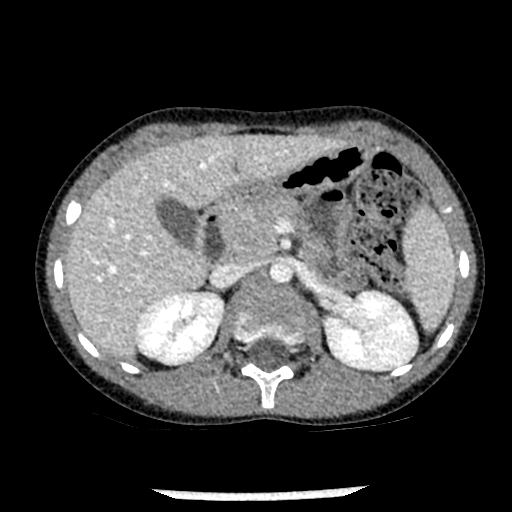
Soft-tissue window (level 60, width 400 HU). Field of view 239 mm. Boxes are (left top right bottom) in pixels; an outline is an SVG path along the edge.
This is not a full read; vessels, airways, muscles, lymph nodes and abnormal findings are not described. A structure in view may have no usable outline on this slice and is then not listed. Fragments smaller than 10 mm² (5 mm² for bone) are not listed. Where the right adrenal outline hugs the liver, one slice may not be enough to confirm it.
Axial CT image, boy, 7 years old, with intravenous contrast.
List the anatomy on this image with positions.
Liver: outline M232 135H317L341 138L347 144L308 157L285 172L231 182L217 198L199 208L189 206L170 191L155 192L151 201L158 225L175 245L199 260L208 273L198 289L162 291L139 308L132 327L134 361L104 351L81 328L70 303L66 283L68 247L87 200L114 171L145 152L193 138Z. The right kidney is at outline M179 291L213 292L222 299L224 310L211 343L192 362L168 365L146 357L138 350L134 338L135 324L141 310L150 300L164 293Z. Gallbladder: outline M159 192H167L171 194L195 213L197 229L194 239V254L177 244L158 221L154 208L153 197Z. Duodenum: (196 206 227 267); (303 246 317 263). Stomach: outline M352 143L365 147L369 152L370 161L360 173L346 183L315 189L301 195L275 194L242 200L224 209L216 205L225 189L236 182L289 173L308 159L345 148Z. Pancreas at outline M276 196L293 198L301 204L304 222L302 228L296 229L290 220L278 217L272 229L277 239V248L272 255L252 261L224 263L230 241L229 225L224 212L241 202Z. Spinal canal: (247 339 288 369). Small intestine: outline M336 187L343 188L352 206V214L347 224L343 261L348 266L364 272L368 279L367 286L356 292H347L320 280L310 269L318 263L319 253L300 237L306 224L305 199L314 192Z. Left kidney at outline M370 289L388 294L400 303L418 335V346L413 356L393 369L374 371L351 367L335 357L328 347L323 318L326 315H348L356 304L354 297Z. Large intestine at outline M378 151L392 154L429 196V201H421L412 209L401 234L400 251L407 269L404 276L406 294L403 296L378 287L365 271L345 260L349 228L355 213L354 186Z. Spleen: outline M421 204L431 206L441 219L449 236L455 265L451 299L441 321L429 335L424 332L420 316L408 294L406 284L410 269L402 251L406 225L414 210Z. The bones are at (54 260 63 287); (66 201 81 224); (78 333 98 356); (121 362 138 373); (236 327 271 341); outline M250 363L262 371L268 373L275 371L282 366H287L293 373V375L290 378H284L278 382L273 394V406L270 408H265L262 405V391L259 384L251 376L244 375L241 371L243 367Z; (392 364 411 375); (437 324 454 347); (459 251 469 277). Skin surface: outline M336 105L379 110L414 130L447 166L473 212L483 249V295L473 330L447 371L424 393L397 411L375 419L339 425H303L283 421L226 425L167 423L116 403L86 381L65 359L48 332L38 302L35 278L36 250L44 219L62 184L80 161L118 128L139 116L164 108L196 106L273 111Z.